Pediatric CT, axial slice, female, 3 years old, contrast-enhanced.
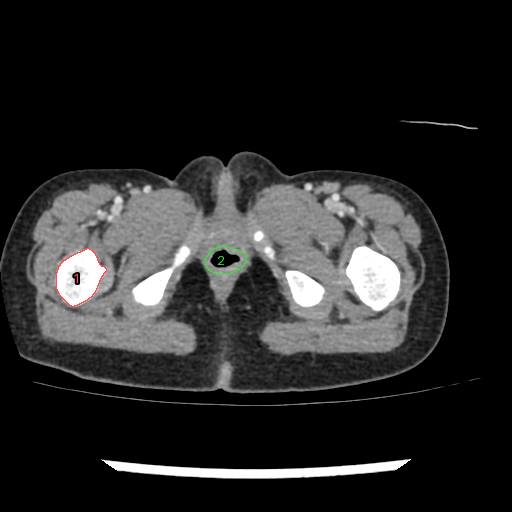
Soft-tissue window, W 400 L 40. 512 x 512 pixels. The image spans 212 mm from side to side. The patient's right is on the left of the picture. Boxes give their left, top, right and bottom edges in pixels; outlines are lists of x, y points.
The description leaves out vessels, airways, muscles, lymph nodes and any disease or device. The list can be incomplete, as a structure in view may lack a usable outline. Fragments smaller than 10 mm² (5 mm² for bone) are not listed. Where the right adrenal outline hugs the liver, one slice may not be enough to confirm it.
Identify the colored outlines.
1: right proximal femur
2: rectum
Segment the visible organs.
The right proximal femur is at outline (86, 248) (91, 249) (95, 253) (99, 263) (106, 268) (106, 271) (101, 277) (92, 296) (77, 305) (71, 306) (59, 295) (56, 289) (56, 272) (63, 260). The rectum is at outline (218, 246) (227, 246) (243, 252) (246, 256) (246, 261) (244, 265) (236, 271) (230, 273) (218, 274) (210, 271) (205, 266) (204, 259) (212, 249). Left proximal femur at outline (360, 246) (370, 248) (387, 258) (396, 266) (398, 271) (399, 281) (397, 291) (390, 302) (380, 310) (374, 309) (358, 296) (352, 280) (346, 273) (346, 267) (354, 250). The other bones are at outline (170, 268) (172, 269) (171, 274) (163, 290) (163, 294) (157, 303) (153, 305) (145, 305) (136, 301) (133, 289) (137, 285) (150, 276); left=174, top=246, right=189, bottom=266; outline (289, 270) (299, 271) (305, 274) (323, 288) (324, 291) (322, 297) (317, 303) (310, 306) (303, 306) (295, 301) (285, 275) (286, 272). The skin surface is at outline (244, 153) (256, 154) (289, 171) (345, 170) (382, 176) (406, 186) (424, 202) (440, 230) (449, 268) (445, 322) (436, 344) (424, 359) (393, 377) (352, 387) (306, 393) (239, 395) (155, 391) (95, 383) (36, 363) (22, 352) (1, 305) (4, 301) (0, 272) (1, 240) (37, 188) (60, 174) (75, 170) (135, 168) (170, 173) (199, 158).